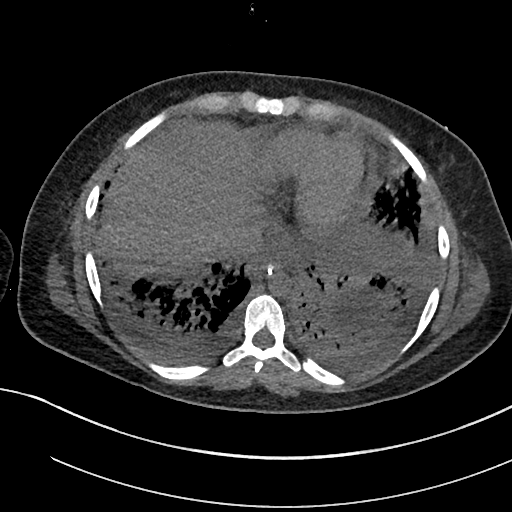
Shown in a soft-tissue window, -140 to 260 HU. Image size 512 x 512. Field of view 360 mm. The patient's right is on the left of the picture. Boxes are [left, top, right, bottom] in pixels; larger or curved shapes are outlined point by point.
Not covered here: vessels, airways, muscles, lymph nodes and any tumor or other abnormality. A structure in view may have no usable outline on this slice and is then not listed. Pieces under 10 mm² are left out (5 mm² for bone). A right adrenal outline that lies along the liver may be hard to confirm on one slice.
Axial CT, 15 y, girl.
Structures:
Spinal canal: [253, 329, 273, 348]
Right lung: outline 239,280 244,280 248,282 249,288 247,292 243,298 226,313 227,314 225,318 217,325 216,329 213,330 208,326 212,319 213,309 216,310 218,308 214,303 213,298 215,296 219,296 223,290 226,290
Left lung: outline 407,182 411,182 414,185 415,193 417,196 415,200 416,208 411,213 413,218 411,227 402,224 400,222 398,215 391,215 385,211 380,203 383,198 386,198 391,201 391,204 394,207 400,200 398,194 401,190 403,190 405,192 405,195 408,197 410,195 410,192 407,187
Heart: outline 287,122 343,126 357,131 365,140 368,169 363,193 351,221 336,235 308,240 299,234 293,180 271,195 264,195 256,185 258,149 270,131
Esophagus: [261, 259, 278, 275]
Liver: outline 210,121 225,122 260,135 253,153 252,179 268,216 263,244 250,253 219,255 185,265 160,268 119,265 106,250 104,207 120,169 137,148 159,132
Skeleton: [85, 186, 98, 217]; outline 88,254 91,255 96,268 100,285 100,303 95,297 90,287 88,277 86,274 86,256; outline 162,113 164,117 160,123 132,145 128,147 126,146 126,142 140,127 154,116 157,116; [151, 364, 206, 379]; [202, 94, 227, 108]; outline 263,295 271,297 281,310 284,325 282,343 295,356 299,363 297,371 285,365 275,356 261,360 262,366 257,372 254,366 260,360 250,354 229,366 224,364 225,355 239,348 245,340 246,328 244,322 249,303 253,299 with a hole 265,322 268,324 276,342 271,348 261,350 252,344 251,339; [240, 93, 297, 114]; outline 309,359 322,369 338,377 342,380 342,383 328,384 316,379 304,369 303,364; [310, 104, 331, 119]; outline 391,135 400,141 418,160 425,173 424,179 422,179 416,173 401,152 391,142 389,138; outline 434,289 437,289 438,291 438,300 436,308 430,320 412,343 403,350 415,335 422,312 424,310 430,294; [438, 226, 449, 257]
Outer skin contour: outline 214,70 240,70 281,77 306,76 360,86 426,114 460,138 481,163 501,216 510,229 511,317 499,336 452,375 410,395 345,411 297,415 226,411 175,401 75,361 35,339 20,319 14,294 9,291 1,296 0,293 1,233 12,242 19,240 32,203 52,167 93,118 125,96 155,82